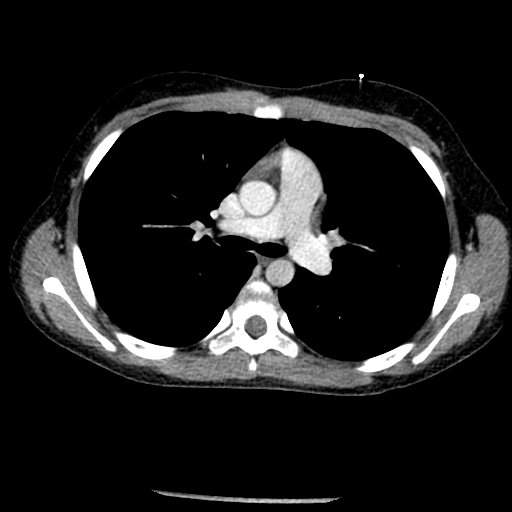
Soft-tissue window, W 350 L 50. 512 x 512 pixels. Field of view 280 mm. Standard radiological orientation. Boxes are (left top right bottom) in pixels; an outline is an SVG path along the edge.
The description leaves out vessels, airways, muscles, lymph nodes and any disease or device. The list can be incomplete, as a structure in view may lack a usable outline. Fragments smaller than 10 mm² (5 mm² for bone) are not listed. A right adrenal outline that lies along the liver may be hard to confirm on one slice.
Axial CT, girl, 8 years old, with intravenous and oral contrast.
On this slice:
[{"structure": "spinal canal", "location": ["(244 316 265 335)"]},
{"structure": "right lung", "location": ["outline M164 112H221L261 120L287 121L284 136L259 157L209 211L210 224L199 219L188 223L141 224L142 228H188L193 232L191 242L207 237L220 247L225 236H237L258 246V251L253 248L245 250L253 255L255 264L219 320L204 336L187 345L154 343L134 335L114 321L98 300L80 247V203L90 177L129 128Z"]},
{"structure": "left lung", "location": ["outline M294 120L376 130L384 134L417 161L441 199L447 224V254L431 307L423 322L405 340L376 355L363 359H340L317 351L294 330L280 302V291L300 268L315 276H328L334 267L331 254L335 248L354 246L370 253L380 251L347 239L340 232L339 225L324 228L329 194L318 164L286 138Z"]},
{"structure": "esophagus", "location": ["(258 253 270 266)"]},
{"structure": "bones", "location": ["outline M49 277H55L58 279L78 311L100 335L112 344L114 347L113 350L107 349L84 325L79 316L66 300L57 294L46 291L43 286V282L46 278Z", "outline M75 247L79 250L81 254L91 285L94 298V304L92 306L83 295L77 281L73 264V254Z", "outline M115 132H118L117 137L91 173L87 177H85V168L94 151L105 138Z", "outline M119 335H128L150 344L168 347L171 348V352L167 358H144L130 351L120 341L118 337Z", "outline M225 311H227L229 315V323L220 331L208 336L219 323Z", "outline M249 302H262L267 306L271 305L278 315L276 320L278 330L294 343L297 348L296 354L293 357L274 348H268L263 352L250 353L236 345L222 353L217 354L212 351L210 348L211 342L232 326L233 313Z with a hole M252 315L261 316L267 324V332L256 340H253L243 329L245 321Z", "(251 282 268 291)", "(255 107 280 117)", "(280 313 292 331)", "outline M407 344L410 345L411 348L401 359L386 368L372 372H365L360 369L371 358L379 356Z", "outline M412 148H417L422 151L433 162L439 172L444 186L445 191L443 194L441 193L436 184L413 153Z", "outline M467 293L474 294L479 298V303L477 307L474 310L463 313L457 317L449 325L424 359L415 363L413 359L432 342L452 316L461 298Z", "outline M452 256L456 262L452 287L443 307L436 314H434V303L442 278V274L446 262Z"]},
{"structure": "skin surface", "location": ["outline M175 71L205 72L282 87L338 79L374 80L414 92L434 105L452 125L510 213V299L495 335L463 361L418 383L373 395L340 396L266 389L150 385L95 365L41 333L22 309L10 281V255L20 230L46 196L64 154L94 112L125 86L151 75Z"]}]